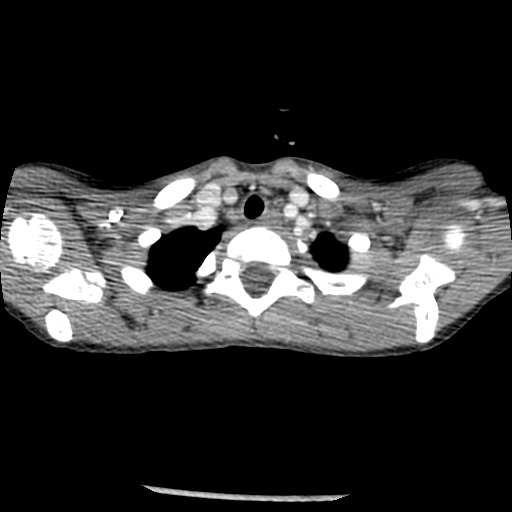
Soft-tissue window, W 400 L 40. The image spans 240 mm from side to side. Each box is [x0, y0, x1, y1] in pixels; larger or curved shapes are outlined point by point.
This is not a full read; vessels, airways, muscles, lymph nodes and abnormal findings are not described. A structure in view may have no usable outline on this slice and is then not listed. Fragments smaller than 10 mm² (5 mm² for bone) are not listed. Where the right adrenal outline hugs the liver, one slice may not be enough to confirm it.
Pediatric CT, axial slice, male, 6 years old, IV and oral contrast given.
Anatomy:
Spinal canal: outline 255,263 263,263 268,265 273,272 273,279 267,288 256,295 252,295 244,288 241,282 241,275 247,266
Right lung: outline 187,226 192,226 203,232 220,227 219,240 194,272 195,280 191,285 182,289 166,289 155,283 147,272 150,250 163,236; 6.9 cm²
Left lung: outline 324,232 331,234 347,249 347,262 344,267 339,270 329,270 322,267 314,258 311,251 311,246 318,235; 2.3 cm²
Esophagus: [257, 210, 282, 225]
Bones: outline 33,214 43,215 55,226 60,235 61,253 57,261 52,266 46,267 45,270 43,270 44,265 39,265 37,261 34,265 26,261 23,263 16,261 9,246 8,234 12,223 20,217 28,224; outline 74,268 82,273 98,272 101,275 104,280 104,284 103,286 99,287 102,292 99,301 87,302 85,300 69,299 44,290 43,287 51,280 66,271 69,272; outline 52,310 57,310 67,317 72,332 70,339 64,341 59,340 53,337 48,331 45,318; outline 127,266 142,271 151,282 151,285 144,293 137,292 125,282 121,271; [138, 228, 160, 246]; outline 187,178 190,178 194,181 194,185 187,195 169,207 159,208 154,205 156,197 167,185 176,180; [198, 252, 215, 275]; outline 257,227 263,227 277,234 286,244 290,260 286,265 277,265 273,268 266,261 253,259 244,261 238,256 231,257 231,260 239,264 238,277 244,291 251,298 260,298 268,292 280,272 277,268 285,268 312,286 311,302 295,295 282,295 254,316 228,295 214,291 206,292 208,285 222,270 223,261 229,257 228,244 239,233; [297, 240, 306, 252]; outline 305,268 334,275 361,275 365,279 364,282 350,294 325,294 304,271; outline 311,173 322,175 331,180 337,186 337,195 334,198 326,198 316,193 307,182 308,175; [348, 233, 370, 252]; outline 423,255 427,255 446,266 454,273 454,278 439,285 434,290 432,295 437,304 438,317 433,335 428,340 421,342 416,339 417,322 414,310 417,304 410,302 395,307 390,307 390,305 402,295 399,289 401,283 419,265 420,257; [446, 225, 464, 248]
Skin surface: outline 287,156 306,158 359,176 380,176 442,158 467,162 483,175 510,209 510,288 443,342 423,351 385,357 328,356 257,347 140,354 80,352 42,341 28,331 1,301 1,208 14,176 23,166 37,162 53,163 111,182 135,183 216,157 260,162